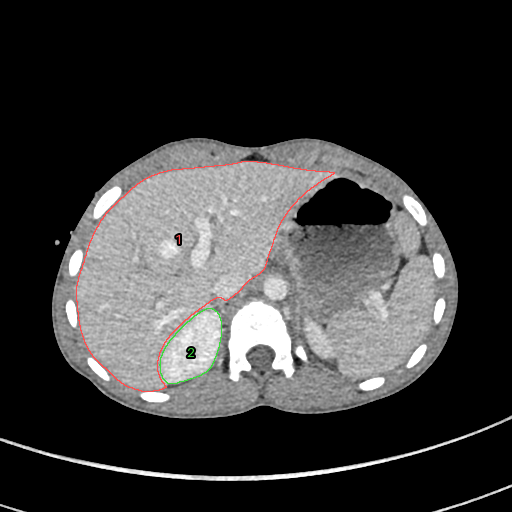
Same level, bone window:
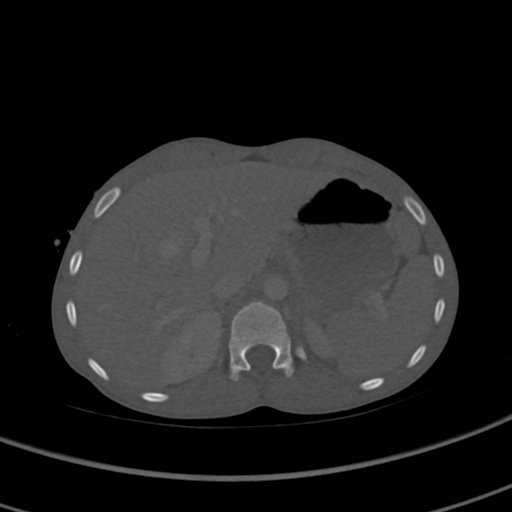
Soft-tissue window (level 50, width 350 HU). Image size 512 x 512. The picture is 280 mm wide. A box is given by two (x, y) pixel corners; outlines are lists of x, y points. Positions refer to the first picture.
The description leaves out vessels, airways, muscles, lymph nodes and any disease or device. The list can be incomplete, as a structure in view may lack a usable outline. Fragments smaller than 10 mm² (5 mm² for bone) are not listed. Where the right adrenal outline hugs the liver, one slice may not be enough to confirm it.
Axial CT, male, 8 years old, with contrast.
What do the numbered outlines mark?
1: liver
2: right kidney
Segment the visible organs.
[{"structure": "vertebral canal", "location": ["(247, 345)-(274, 368)"]},
{"structure": "liver", "location": ["outline (241, 161) (334, 173) (308, 190) (287, 212) (277, 229) (265, 267) (259, 274) (229, 299) (217, 297) (211, 300) (169, 336) (157, 361) (159, 376) (166, 387) (141, 391) (124, 385) (92, 356) (78, 320) (76, 285) (96, 227) (121, 197) (151, 175) (171, 169)"], "area": "area 93.5 cm²"},
{"structure": "spleen", "location": ["outline (400, 210) (407, 211) (413, 218) (421, 236) (417, 252) (425, 254) (431, 263) (435, 296) (430, 330) (401, 366) (352, 380) (336, 368) (336, 352) (328, 336) (327, 325) (340, 312) (374, 310) (388, 301) (398, 275) (408, 262) (393, 227)"], "area": "area 26.1 cm²"},
{"structure": "stomach", "location": ["outline (336, 175) (364, 182) (394, 201) (396, 210) (391, 229) (400, 256) (395, 273) (363, 297) (362, 309) (342, 310) (325, 321) (317, 321) (305, 308) (292, 276) (282, 226) (306, 195)"], "area": "area 37.3 cm²"},
{"structure": "right adrenal", "location": ["(208, 300)-(225, 312)"]},
{"structure": "left adrenal", "location": ["(295, 298)-(300, 334)"]},
{"structure": "right kidney", "location": ["outline (206, 308) (217, 311) (221, 320) (219, 347) (211, 367) (199, 376) (177, 383) (167, 383) (162, 378) (159, 365) (165, 346) (187, 321)"], "area": "area 9.6 cm²"},
{"structure": "left kidney", "location": ["outline (305, 315) (309, 315) (322, 327) (325, 332) (335, 354) (335, 357) (332, 361) (323, 361) (316, 355) (309, 346) (302, 331) (302, 318)"], "area": "area 2.7 cm²"},
{"structure": "bone", "location": ["(66, 301)-(76, 324)", "(69, 251)-(81, 274)", "(88, 359)-(107, 378)", "outline (114, 187) (117, 187) (120, 191) (118, 197) (101, 215) (96, 217) (94, 215) (94, 209) (96, 204) (106, 192)", "(142, 392)-(167, 401)", "outline (252, 302) (266, 304) (281, 316) (289, 338) (293, 370) (290, 375) (272, 365) (275, 352) (269, 345) (257, 343) (246, 352) (245, 356) (249, 367) (241, 370) (236, 379) (231, 377) (229, 341) (232, 321) (243, 307)", "(296, 348)-(305, 357)", "(361, 378)-(383, 389)", "(404, 197)-(425, 223)", "(409, 346)-(425, 365)", "(434, 254)-(443, 276)", "(434, 300)-(445, 321)"]},
{"structure": "body surface (skin)", "location": ["outline (187, 138) (208, 138) (244, 147) (313, 138) (352, 150) (396, 174) (431, 213) (447, 243) (457, 273) (455, 316) (447, 340) (435, 360) (406, 387) (382, 399) (345, 411) (317, 415) (261, 406) (215, 419) (169, 419) (122, 405) (81, 375) (62, 354) (52, 324) (52, 294) (68, 239) (94, 195) (117, 172) (155, 148)"]}]